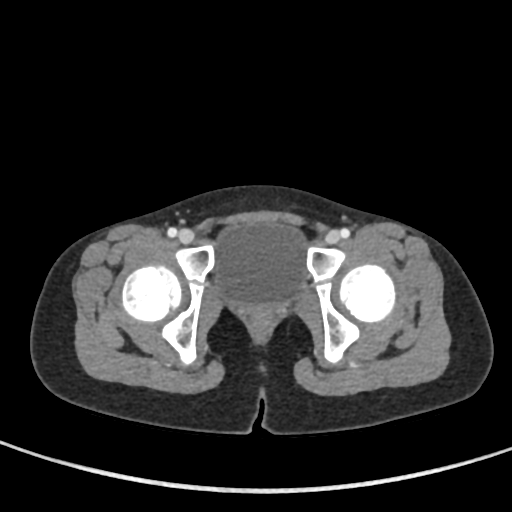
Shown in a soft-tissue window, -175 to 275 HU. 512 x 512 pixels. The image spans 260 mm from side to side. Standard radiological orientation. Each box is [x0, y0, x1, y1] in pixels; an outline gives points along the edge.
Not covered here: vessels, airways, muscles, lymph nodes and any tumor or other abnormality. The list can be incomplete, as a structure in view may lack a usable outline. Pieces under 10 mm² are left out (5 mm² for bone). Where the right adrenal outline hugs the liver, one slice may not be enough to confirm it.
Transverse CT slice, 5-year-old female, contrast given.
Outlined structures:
| Label | Position |
|---|---|
| Urinary bladder | outline 260,223 292,226 304,235 306,255 301,289 292,300 282,303 239,304 227,301 219,294 215,279 217,238 231,226 |
| Rectum | outline 255,312 268,312 273,316 273,322 265,335 261,338 255,335 249,322 249,317 251,314 |
| Uterus and cervix | [247, 306, 270, 311] |
| Right proximal femur | outline 159,266 170,270 177,279 180,289 179,303 174,308 170,307 161,319 139,319 130,314 124,307 122,296 125,282 137,270 |
| Left proximal femur | outline 363,265 381,268 390,277 393,284 393,305 391,310 384,318 375,322 359,319 340,299 340,285 343,277 351,269 |
| Other bones | outline 190,282 202,285 203,290 201,293 196,326 196,356 190,363 186,364 180,358 177,350 162,335 162,330 166,324 175,319 189,307 191,302; outline 204,245 210,245 213,248 213,266 206,273 204,280 202,282 196,279 189,280 178,263 176,253 180,250 195,248; outline 311,247 335,249 339,250 344,254 344,259 335,273 330,278 318,281 314,280 313,275 307,267 307,254 308,249; outline 328,282 331,284 329,300 332,306 337,312 355,325 359,332 358,337 343,351 342,356 335,362 329,361 324,356 324,324 320,298 316,289 316,286 |
| Skin surface | outline 246,185 284,186 311,192 407,224 445,247 467,276 489,324 493,354 481,386 466,399 440,409 363,431 307,437 281,437 261,430 227,437 153,429 81,411 53,394 41,381 32,363 30,330 40,291 59,256 80,238 105,226 204,192 |